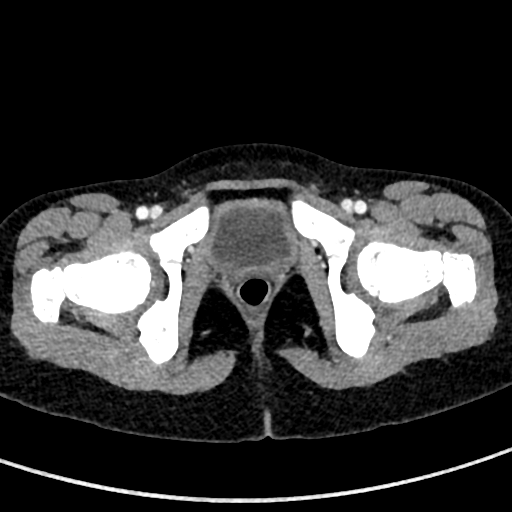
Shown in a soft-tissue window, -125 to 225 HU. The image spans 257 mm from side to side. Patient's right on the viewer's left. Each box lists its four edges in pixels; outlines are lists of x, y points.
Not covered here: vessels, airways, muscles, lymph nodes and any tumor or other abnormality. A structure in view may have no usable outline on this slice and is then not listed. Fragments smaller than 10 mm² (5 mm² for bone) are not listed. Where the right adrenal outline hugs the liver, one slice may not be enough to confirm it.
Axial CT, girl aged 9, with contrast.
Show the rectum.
Outline (251, 276) (262, 276) (267, 278) (271, 283) (271, 291) (267, 300) (260, 308) (255, 310) (249, 309) (241, 304) (236, 297) (235, 293) (238, 285) (243, 280).
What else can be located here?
Right proximal femur: outline (119, 252) (140, 254) (149, 268) (148, 292) (136, 308) (126, 312) (109, 312) (65, 298) (61, 301) (56, 321) (47, 322) (38, 318) (33, 308) (31, 286) (32, 277) (38, 270) (84, 264)
Urinary bladder: outline (261, 198) (277, 201) (287, 211) (297, 247) (293, 263) (282, 269) (255, 272) (214, 267) (205, 251) (205, 240) (214, 210) (229, 200)
Left proximal femur: outline (371, 243) (386, 243) (419, 252) (442, 250) (467, 254) (474, 263) (475, 293) (472, 299) (465, 304) (452, 305) (442, 282) (399, 301) (376, 299) (360, 285) (356, 276) (360, 252)
Other bones: outline (200, 207) (207, 210) (207, 229) (198, 241) (184, 249) (180, 261) (181, 295) (177, 314) (177, 348) (170, 358) (157, 363) (150, 358) (140, 341) (138, 322) (157, 301) (167, 297) (170, 282) (158, 254) (150, 244) (150, 238); outline (296, 201) (327, 214) (353, 232) (347, 256) (340, 270) (339, 282) (346, 294) (356, 296) (373, 313) (374, 332) (366, 351) (359, 357) (345, 352) (338, 344) (334, 307) (328, 286) (329, 256) (319, 241) (306, 237) (296, 228) (292, 214) (292, 205)
Outer skin contour: outline (246, 143) (283, 144) (353, 166) (453, 178) (483, 190) (509, 208) (510, 388) (450, 411) (358, 435) (216, 445) (127, 437) (1, 399) (1, 217) (47, 192) (148, 176) (204, 150)